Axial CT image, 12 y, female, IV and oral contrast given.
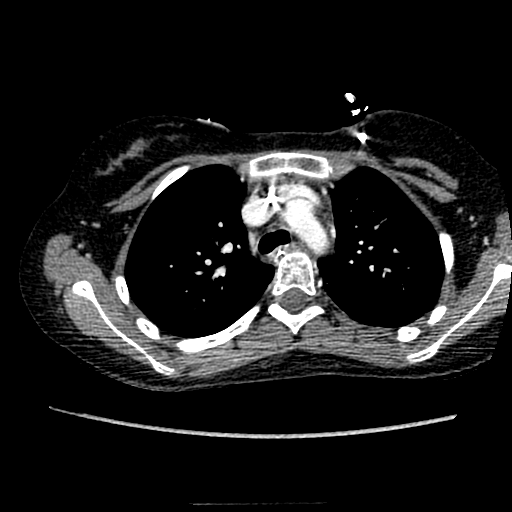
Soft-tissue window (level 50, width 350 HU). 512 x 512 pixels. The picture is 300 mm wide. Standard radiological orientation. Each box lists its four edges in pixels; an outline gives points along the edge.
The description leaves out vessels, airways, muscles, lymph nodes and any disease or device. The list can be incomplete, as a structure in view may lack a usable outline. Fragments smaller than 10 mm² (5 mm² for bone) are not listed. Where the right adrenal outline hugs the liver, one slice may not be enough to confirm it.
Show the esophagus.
At left=274, top=244, right=301, bottom=260.
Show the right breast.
Outline (162, 115) (218, 126) (226, 133) (225, 144) (213, 153) (185, 153) (168, 158) (143, 174) (120, 195) (104, 203) (82, 206) (70, 200) (66, 186) (72, 171) (98, 138) (121, 124).
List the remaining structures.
Spinal canal: outline (291, 289) (299, 289) (306, 296) (306, 301) (304, 305) (300, 309) (295, 311) (285, 308) (281, 302) (283, 294)
Right lung: outline (206, 166) (228, 168) (245, 187) (239, 205) (239, 216) (245, 229) (243, 247) (249, 257) (271, 266) (273, 275) (256, 301) (227, 326) (206, 335) (177, 335) (152, 320) (133, 299) (126, 280) (126, 263) (134, 236) (153, 202) (177, 180) with a hole (212, 236) (220, 244) (228, 240) (240, 243) (242, 249) (219, 254) with a hole (206, 257) (212, 260) (210, 267) (203, 264) with a hole (222, 263) (228, 265) (226, 275) (212, 282) (209, 270) with a hole (196, 269) (208, 271) (197, 276) (193, 273)
Left lung: outline (360, 168) (369, 168) (384, 176) (410, 202) (435, 233) (443, 260) (441, 283) (431, 308) (394, 327) (364, 323) (352, 317) (328, 293) (328, 283) (320, 272) (319, 264) (336, 255) (332, 194) (348, 175) with a hole (386, 214) (388, 219) (374, 230) (373, 225) with a hole (385, 265) (392, 272) (382, 279) (381, 269)
Left breast: outline (384, 110) (415, 114) (459, 135) (495, 169) (501, 196) (496, 200) (482, 197) (425, 159) (413, 156) (381, 157) (362, 148) (343, 148) (332, 139) (338, 130)
Bones: outline (82, 280) (85, 280) (90, 284) (96, 301) (111, 324) (117, 330) (124, 334) (127, 338) (129, 338) (142, 348) (143, 351) (137, 349) (133, 345) (124, 340) (120, 335) (118, 335) (105, 322) (97, 307) (91, 300) (85, 296) (78, 295) (72, 291) (73, 285); left=116, top=277, right=128, bottom=303; left=137, top=318, right=158, bottom=339; outline (147, 354) (157, 362) (168, 368) (172, 368) (173, 370) (169, 373) (166, 369) (162, 371) (156, 370) (146, 356); outline (183, 167) (187, 169) (181, 176) (167, 185) (154, 197) (152, 196) (155, 189) (166, 176) (174, 170); outline (255, 307) (258, 310) (247, 328) (233, 336) (226, 342) (213, 347) (207, 347) (196, 352) (187, 352) (178, 345) (180, 342) (186, 339) (200, 338) (220, 332) (229, 327); outline (277, 153) (299, 153) (318, 156) (326, 160) (327, 164) (331, 168) (331, 171) (329, 171) (327, 176) (324, 177) (306, 175) (294, 171) (281, 171) (275, 174) (266, 172) (250, 174) (250, 162) (252, 160); outline (273, 303) (276, 303) (290, 315) (300, 314) (313, 306) (318, 306) (323, 311) (303, 323) (294, 333) (288, 325) (274, 317) (268, 311) (268, 308); outline (295, 252) (300, 252) (304, 254) (311, 263) (311, 270) (313, 273) (313, 287) (315, 292) (311, 295) (296, 284) (283, 291) (279, 295) (276, 295) (273, 293) (273, 290) (278, 280) (278, 265) (287, 254); left=398, top=326, right=419, bottom=341; outline (501, 263) (510, 266) (509, 276) (507, 278) (502, 278) (493, 287) (485, 301) (479, 308) (467, 320) (451, 331) (442, 340) (436, 351) (431, 356) (417, 361) (409, 359) (408, 356) (410, 354) (424, 350) (446, 334) (481, 300) (491, 285) (495, 267); left=428, top=306, right=446, bottom=324; outline (441, 234) (447, 235) (451, 242) (453, 260) (449, 270) (446, 267) (440, 243)
Skin surface: outline (379, 110) (412, 112) (452, 128) (499, 174) (501, 191) (510, 210) (510, 302) (503, 314) (495, 344) (480, 365) (467, 371) (418, 381) (321, 374) (213, 389) (156, 391) (123, 383) (89, 367) (53, 341) (32, 318) (18, 280) (24, 245) (40, 215) (64, 186) (78, 157) (107, 130) (136, 118) (168, 114) (209, 117) (240, 132) (323, 132) (350, 126)